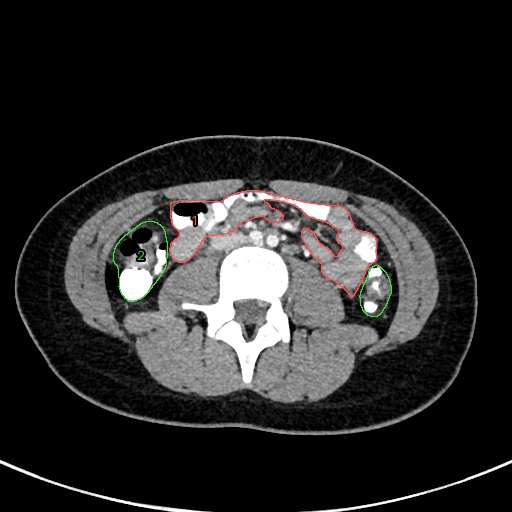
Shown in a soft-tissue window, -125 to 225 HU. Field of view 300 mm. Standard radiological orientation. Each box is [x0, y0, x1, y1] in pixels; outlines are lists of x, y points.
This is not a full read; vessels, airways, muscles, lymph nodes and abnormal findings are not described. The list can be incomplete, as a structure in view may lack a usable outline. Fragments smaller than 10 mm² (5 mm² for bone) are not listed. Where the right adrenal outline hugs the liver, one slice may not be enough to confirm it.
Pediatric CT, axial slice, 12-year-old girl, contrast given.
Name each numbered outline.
1: small intestine
2: large intestine
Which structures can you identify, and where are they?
Small intestine: outline 246,190 342,206 349,212 356,229 371,233 377,241 376,259 365,270 354,295 350,297 322,273 321,264 301,237 302,229 308,228 336,256 342,248 336,240 338,230 282,201 264,200 281,212 283,217 279,221 269,221 262,215 245,220 227,233 205,237 188,260 178,262 172,258 170,243 179,232 171,222 171,202 220,201; 28.2 cm²
Large intestine: outline 145,221 157,222 165,231 166,265 159,278 143,297 128,301 121,294 118,286 118,269 113,261 113,252 116,244 125,234; [359, 265, 391, 316]; 15.4 cm²
Bones: outline 243,247 274,252 287,272 287,286 278,299 287,317 288,341 280,339 259,352 248,382 242,378 235,349 222,339 208,334 206,313 183,307 185,303 215,304 220,296 222,263 234,250 with a hole 255,297 272,305 266,314 267,323 258,330 252,341 246,343 239,325 232,319 232,302
Skin surface: outline 224,134 296,136 349,148 403,178 452,224 465,244 475,271 477,314 463,364 452,384 432,404 393,425 349,434 291,435 242,427 184,427 133,419 98,407 72,391 48,366 22,321 14,290 21,251 39,220 73,189 131,156 176,140